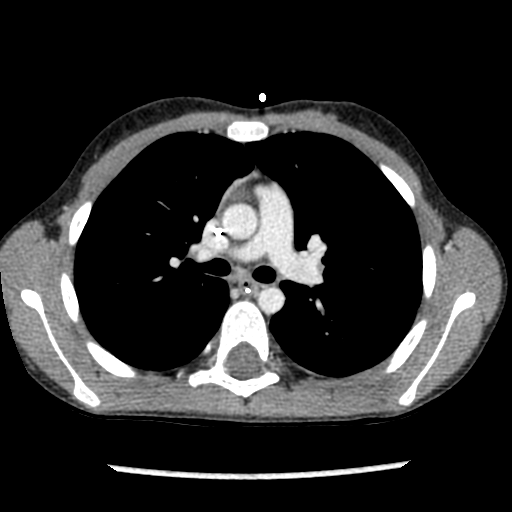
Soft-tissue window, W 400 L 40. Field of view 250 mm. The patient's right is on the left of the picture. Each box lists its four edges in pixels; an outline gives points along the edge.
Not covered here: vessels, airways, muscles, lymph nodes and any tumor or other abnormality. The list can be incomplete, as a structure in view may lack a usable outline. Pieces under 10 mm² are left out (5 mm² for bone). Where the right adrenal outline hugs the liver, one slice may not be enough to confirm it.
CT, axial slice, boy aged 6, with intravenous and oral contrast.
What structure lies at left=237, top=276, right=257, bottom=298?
Esophagus.
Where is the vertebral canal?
At left=227, top=343, right=262, bottom=380.
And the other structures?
Right lung: outline (186, 132) (205, 136) (212, 134) (240, 144) (240, 173) (223, 190) (213, 214) (203, 224) (198, 240) (185, 241) (187, 250) (181, 257) (171, 255) (167, 264) (177, 272) (187, 260) (196, 264) (217, 258) (224, 260) (229, 267) (224, 275) (208, 271) (202, 273) (227, 285) (228, 301) (217, 328) (195, 356) (173, 367) (147, 369) (123, 361) (88, 327) (76, 291) (76, 249) (96, 201) (121, 172) (155, 142)
Heart: outline (253, 171) (267, 174) (280, 185) (287, 195) (293, 215) (293, 237) (287, 249) (275, 259) (256, 266) (246, 265) (236, 258) (220, 237) (216, 221) (216, 211) (227, 189) (238, 178)
Left lung: outline (300, 132) (333, 136) (360, 152) (408, 206) (419, 239) (421, 294) (405, 334) (381, 360) (346, 375) (319, 373) (295, 361) (270, 328) (270, 321) (286, 303) (286, 294) (280, 285) (282, 282) (289, 281) (308, 288) (324, 282) (326, 265) (323, 259) (328, 253) (328, 243) (316, 231) (309, 235) (304, 248) (296, 246) (296, 213) (288, 192) (255, 162) (249, 171) (243, 173) (242, 150) (251, 142) with a hole (316, 295) (322, 300) (333, 323) (321, 316) (313, 303) (307, 300)
Bone: outline (24, 289) (34, 291) (40, 297) (47, 324) (58, 348) (82, 382) (97, 397) (99, 400) (98, 404) (92, 406) (75, 396) (73, 392) (75, 380) (68, 367) (55, 350) (49, 338) (44, 322) (39, 313) (35, 308) (29, 306) (22, 299) (21, 292); left=60, top=275, right=77, bottom=320; outline (86, 203) (88, 203) (90, 206) (89, 214) (78, 237) (74, 242) (71, 242) (69, 240) (69, 228) (72, 218) (75, 213); outline (91, 343) (95, 344) (123, 363) (132, 373) (132, 375) (128, 377) (118, 376) (104, 368) (91, 354) (88, 348) (88, 345); outline (245, 301) (255, 306) (263, 319) (267, 336) (267, 357) (263, 360) (254, 346) (247, 341) (240, 341) (228, 351) (222, 361) (223, 371) (240, 381) (272, 373) (278, 377) (277, 381) (253, 391) (247, 396) (238, 395) (213, 382) (192, 385) (189, 382) (192, 375) (209, 370) (216, 365) (225, 316) (232, 306); left=228, top=122, right=267, bottom=140; outline (382, 166) (385, 166) (392, 170) (407, 184) (414, 197) (414, 201) (412, 204) (410, 204) (403, 197) (383, 172); outline (422, 321) (425, 322) (425, 327) (415, 347) (400, 366) (392, 371) (388, 371) (388, 368) (400, 344) (411, 330); outline (466, 292) (471, 292) (474, 294) (475, 299) (473, 304) (463, 309) (454, 318) (438, 354) (418, 382) (413, 399) (408, 404) (400, 403) (399, 399) (426, 366) (438, 346) (446, 329) (451, 311) (456, 300) (459, 296); left=423, top=247, right=436, bottom=295
Body surface (skin): outline (177, 96) (204, 97) (242, 106) (301, 99) (347, 101) (369, 108) (393, 123) (414, 146) (444, 194) (489, 235) (510, 275) (510, 292) (499, 319) (464, 376) (434, 400) (400, 417) (305, 426) (260, 426) (197, 419) (101, 418) (64, 403) (43, 388) (22, 359) (1, 302) (1, 233) (58, 187) (87, 145) (109, 123) (148, 102)